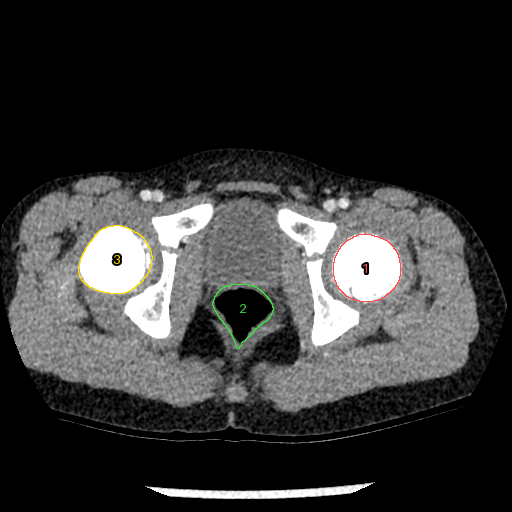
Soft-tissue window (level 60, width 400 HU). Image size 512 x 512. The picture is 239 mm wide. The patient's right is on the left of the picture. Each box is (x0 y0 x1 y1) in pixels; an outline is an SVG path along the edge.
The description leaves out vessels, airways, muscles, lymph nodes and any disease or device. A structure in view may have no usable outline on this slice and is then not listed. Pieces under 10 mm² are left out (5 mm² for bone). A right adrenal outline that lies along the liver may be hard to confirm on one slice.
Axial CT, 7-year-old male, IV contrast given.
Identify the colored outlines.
1: left femoral head
2: rectum
3: right proximal femur
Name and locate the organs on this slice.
- Right proximal femur: outline M113 225H121L140 234L149 246L152 256L147 275L134 288L124 293H109L93 289L81 280L78 273L80 258L88 243L100 229Z; 8.6 cm²
- Urinary bladder: outline M240 197L263 202L273 214L278 241L276 288L243 281L213 284L205 277L206 249L216 210L221 204Z; 12.2 cm²
- Rectum: outline M231 284H248L257 287L270 299L273 307L270 317L256 328L241 343L239 348H236L230 332L212 305L216 293L222 287Z; 5.4 cm²
- Left femoral head: outline M364 233L387 240L396 250L400 262V276L397 284L384 297L374 301H359L346 296L336 285L333 276L334 257L340 246L353 236Z; 8.1 cm²
- Other bones: outline M164 251L170 252L176 257L168 304L170 329L164 337H153L143 331L126 314L124 309L129 299L159 280L163 269L162 253Z; outline M200 204H208L212 209L211 216L206 224L194 233L180 240L176 246H164L158 238L152 222L153 219L158 216L174 214Z; outline M283 209L291 210L314 220L334 224L335 230L333 235L321 253L315 252L309 255L300 243L290 237L281 228L278 222V214Z; outline M316 260H320L321 262V280L325 290L334 299L344 303L358 313V320L353 326L335 339L322 345H316L312 341L314 302L307 264L308 262Z
- Skin surface: outline M222 148L291 154L335 172L428 194L459 212L483 244L505 297V310L495 343L473 387L459 399L426 411L357 429L301 437L240 431H139L76 417L52 406L26 367L1 302V220L26 195L57 178L88 172L144 170L198 152Z